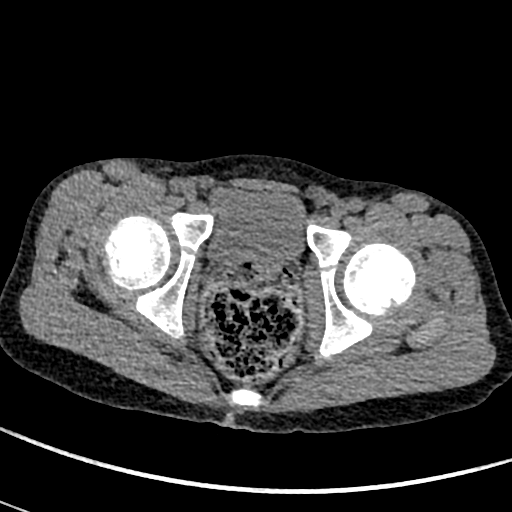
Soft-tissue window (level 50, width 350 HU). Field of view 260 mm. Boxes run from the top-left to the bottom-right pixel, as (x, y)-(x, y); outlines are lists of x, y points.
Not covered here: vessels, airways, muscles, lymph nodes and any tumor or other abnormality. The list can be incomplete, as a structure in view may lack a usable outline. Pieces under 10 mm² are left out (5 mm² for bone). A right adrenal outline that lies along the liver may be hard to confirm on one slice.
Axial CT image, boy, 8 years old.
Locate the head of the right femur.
Outline (130, 216) (142, 216) (158, 224) (165, 232) (170, 247) (170, 260) (166, 272) (156, 283) (142, 289) (126, 289) (117, 285) (111, 279) (104, 260) (103, 247) (109, 229).
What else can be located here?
- Rectum: outline (233, 257) (258, 257) (281, 262) (295, 272) (303, 291) (304, 339) (297, 357) (278, 376) (251, 385) (234, 383) (216, 369) (206, 354) (199, 332) (201, 298) (208, 273) (216, 262)
- Bladder: outline (213, 186) (280, 193) (299, 199) (303, 204) (303, 252) (295, 258) (257, 254) (208, 255) (215, 229) (215, 212) (210, 195)
- Head of the left femur: outline (374, 243) (385, 243) (399, 248) (410, 260) (415, 276) (415, 284) (408, 298) (394, 310) (380, 316) (369, 315) (357, 309) (350, 302) (343, 288) (344, 269) (350, 258) (361, 248)
- Remaining bones: outline (183, 250) (187, 254) (192, 255) (194, 260) (182, 301) (182, 333) (173, 338) (137, 310) (136, 304) (140, 296) (163, 287) (173, 277) (179, 266); (171, 213)-(213, 250); (232, 390)-(259, 405); (307, 225)-(350, 267); outline (333, 268) (335, 269) (333, 284) (339, 301) (346, 309) (370, 324) (371, 331) (367, 336) (341, 351) (324, 356) (320, 351) (326, 328) (325, 300) (321, 274) (323, 271) (327, 272)
- Body surface (skin): outline (235, 154) (289, 158) (346, 178) (395, 184) (428, 194) (459, 212) (483, 242) (503, 299) (510, 307) (510, 381) (474, 407) (426, 421) (338, 433) (274, 434) (181, 421) (97, 403) (26, 371) (1, 353) (1, 282) (16, 257) (28, 214) (49, 182) (74, 166) (108, 158) (189, 161)